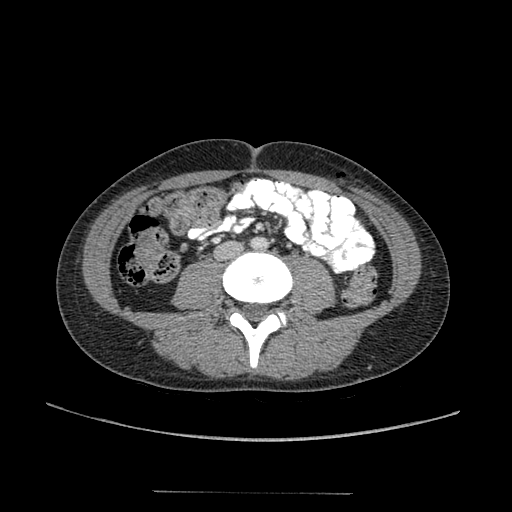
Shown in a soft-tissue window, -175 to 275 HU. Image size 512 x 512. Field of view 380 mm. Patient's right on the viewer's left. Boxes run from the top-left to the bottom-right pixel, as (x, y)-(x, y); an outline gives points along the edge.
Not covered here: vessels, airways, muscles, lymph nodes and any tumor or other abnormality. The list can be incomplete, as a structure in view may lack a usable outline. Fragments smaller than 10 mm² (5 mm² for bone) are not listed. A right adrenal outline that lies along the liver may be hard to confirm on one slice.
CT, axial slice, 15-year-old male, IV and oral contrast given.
On this slice:
Large intestine: outline (202, 185) (222, 189) (235, 185) (235, 188) (214, 223) (189, 226) (181, 235) (167, 230) (169, 245) (182, 262) (176, 276) (159, 285) (133, 287) (127, 284) (118, 274) (115, 260) (119, 248) (127, 240) (130, 217) (155, 196); outline (368, 264) (374, 265) (377, 268) (378, 295) (376, 299) (369, 304) (352, 309) (344, 306) (339, 300) (341, 289) (349, 282) (353, 272) (358, 267)
Small intestine: outline (254, 177) (282, 180) (306, 190) (347, 197) (373, 238) (372, 258) (346, 272) (335, 272) (324, 260) (284, 237) (282, 229) (286, 221) (281, 216) (255, 208) (242, 214) (255, 218) (242, 233) (225, 231) (202, 241) (188, 238) (190, 229) (207, 229) (216, 225) (229, 199)
Bones: outline (249, 252) (270, 254) (287, 267) (292, 284) (291, 288) (281, 298) (269, 302) (250, 302) (239, 300) (225, 290) (222, 276) (226, 268) (239, 256); outline (235, 312) (240, 314) (254, 329) (270, 314) (273, 314) (279, 318) (280, 317) (278, 312) (282, 312) (285, 316) (285, 324) (281, 322) (280, 326) (274, 331) (270, 332) (262, 342) (259, 349) (257, 365) (255, 367) (252, 367) (250, 365) (249, 346) (245, 336) (239, 328) (233, 326) (230, 322) (229, 318)
Skin surface: outline (211, 139) (238, 140) (252, 145) (300, 142) (318, 146) (359, 164) (410, 205) (437, 239) (449, 278) (447, 310) (428, 345) (402, 366) (378, 377) (344, 387) (303, 392) (247, 390) (192, 393) (165, 389) (118, 375) (88, 356) (64, 324) (56, 292) (58, 262) (72, 227) (102, 192) (128, 172) (183, 144)